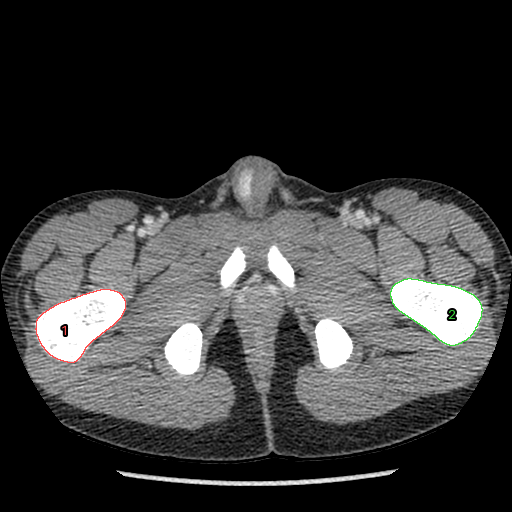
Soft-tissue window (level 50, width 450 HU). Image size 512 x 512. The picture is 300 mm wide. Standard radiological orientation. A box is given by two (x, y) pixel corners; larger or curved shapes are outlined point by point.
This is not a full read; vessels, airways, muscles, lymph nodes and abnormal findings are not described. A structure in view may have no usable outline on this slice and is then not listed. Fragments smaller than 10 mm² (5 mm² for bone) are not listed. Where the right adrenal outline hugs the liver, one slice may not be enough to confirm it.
Pediatric CT, axial slice, boy, 12 years old, with intravenous and oral contrast.
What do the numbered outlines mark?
1: right proximal femur
2: left proximal femur
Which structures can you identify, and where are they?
The right proximal femur is at outline (100, 289) (114, 290) (122, 295) (125, 309) (121, 317) (94, 339) (76, 361) (67, 362) (50, 355) (36, 334) (37, 318) (60, 302). Prostate: (242, 285)-(273, 313). Left proximal femur at outline (407, 278) (451, 285) (473, 294) (479, 300) (482, 311) (470, 337) (455, 345) (446, 344) (399, 311) (392, 303) (390, 291) (395, 283). Other bones: (165, 323)-(201, 374); (220, 249)-(245, 286); (268, 247)-(293, 286); (315, 319)-(352, 368). The outer skin contour is at outline (249, 156) (269, 160) (286, 172) (330, 191) (385, 178) (439, 182) (467, 195) (491, 218) (510, 245) (510, 299) (481, 376) (445, 425) (389, 449) (341, 459) (310, 461) (269, 457) (245, 463) (188, 463) (136, 455) (86, 439) (69, 429) (46, 402) (20, 355) (1, 298) (1, 261) (23, 228) (50, 204) (82, 192) (117, 189) (166, 198) (181, 196).